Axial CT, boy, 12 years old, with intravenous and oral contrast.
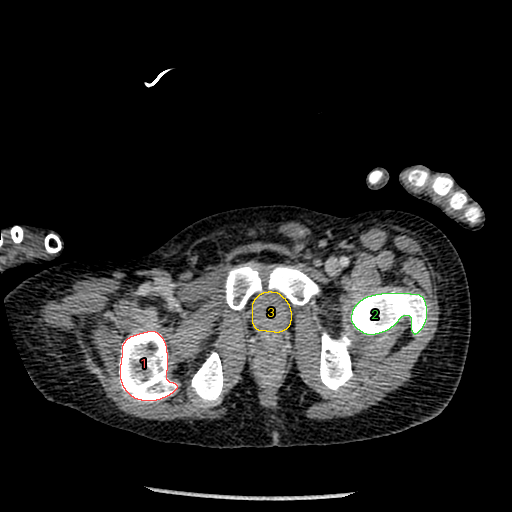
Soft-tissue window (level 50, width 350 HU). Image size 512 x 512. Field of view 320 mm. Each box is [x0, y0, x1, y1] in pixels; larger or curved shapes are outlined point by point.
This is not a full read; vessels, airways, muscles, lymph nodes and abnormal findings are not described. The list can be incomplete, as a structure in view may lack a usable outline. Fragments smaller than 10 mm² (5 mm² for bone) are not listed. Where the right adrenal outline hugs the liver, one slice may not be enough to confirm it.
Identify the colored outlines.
1: right proximal femur
2: left proximal femur
3: urinary bladder
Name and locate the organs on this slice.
- Right proximal femur: outline 147,331 155,331 163,338 167,352 166,378 177,385 172,393 156,400 134,398 125,390 120,379 123,343 130,336; 11.8 cm²
- Urinary bladder: [252, 291, 291, 332]; 5.4 cm²
- Rectum: [253, 348, 285, 387]; 4.0 cm²
- Left proximal femur: [351, 293, 426, 334]; 9.7 cm²
- Other bones: [11, 227, 22, 242]; [44, 235, 60, 252]; [192, 353, 223, 399]; [226, 267, 261, 309]; [269, 268, 318, 304]; [320, 334, 352, 389]; [371, 173, 381, 182]; [408, 170, 426, 185]; [433, 177, 451, 195]; [451, 193, 465, 208]; [466, 208, 477, 220]
- Skin surface: outline 263,205 297,206 336,216 352,216 371,210 406,211 429,220 444,233 465,271 471,328 459,383 437,415 405,431 356,443 219,450 161,443 110,427 55,403 40,391 22,359 5,304 8,294 27,271 23,268 1,271 2,230 15,225 51,230 61,241 63,255 71,260 124,260 153,251 187,226 212,214; [370, 171, 387, 185]; outline 412,166 430,168 452,178 481,209 483,218 480,225 475,228 464,227 409,193 400,182 399,176 404,170